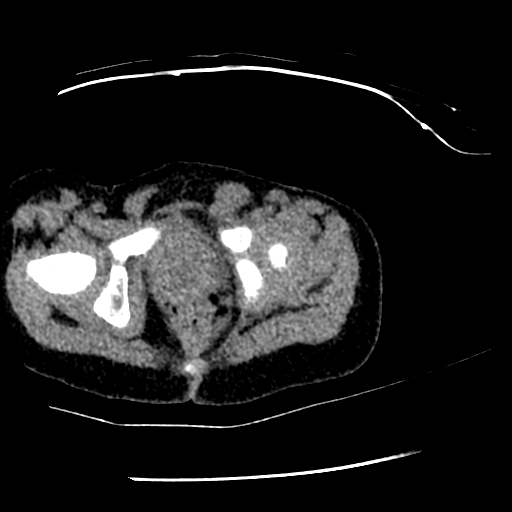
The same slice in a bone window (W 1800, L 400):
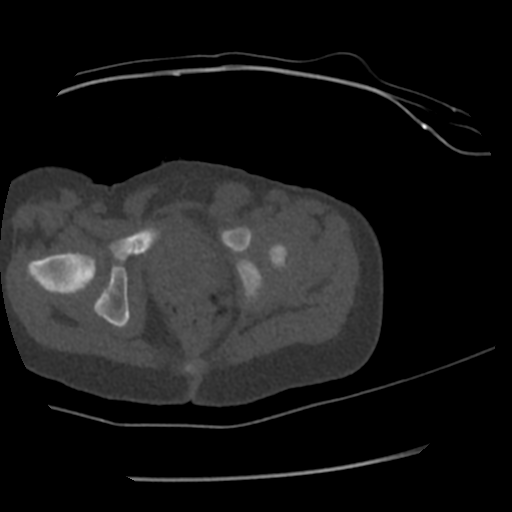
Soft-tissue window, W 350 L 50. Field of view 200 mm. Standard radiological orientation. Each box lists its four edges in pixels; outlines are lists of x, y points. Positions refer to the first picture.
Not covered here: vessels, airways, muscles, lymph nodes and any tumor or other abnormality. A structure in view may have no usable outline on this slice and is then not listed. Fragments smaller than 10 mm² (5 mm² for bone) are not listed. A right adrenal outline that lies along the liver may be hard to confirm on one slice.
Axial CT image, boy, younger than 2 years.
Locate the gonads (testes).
Outline (146, 184) (156, 185) (157, 191) (147, 200) (143, 211) (138, 216) (132, 216) (125, 213) (123, 210) (123, 205) (128, 195) (134, 190); outline (229, 181) (236, 182) (245, 187) (249, 191) (248, 200) (246, 203) (238, 208) (224, 205) (216, 199) (215, 194) (217, 189) (221, 185).
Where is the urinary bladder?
Outline (176, 235) (189, 236) (204, 244) (212, 254) (217, 270) (212, 280) (202, 287) (163, 295) (154, 289) (149, 280) (148, 261) (153, 250) (161, 241).
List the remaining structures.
Right proximal femur: outline (68, 252) (87, 254) (94, 260) (94, 275) (83, 289) (68, 294) (54, 293) (44, 289) (30, 275) (28, 264) (31, 260) (43, 259) (51, 255)
Rectum: outline (208, 286) (220, 286) (227, 292) (230, 299) (229, 318) (222, 332) (211, 344) (198, 352) (188, 353) (166, 317) (164, 304) (170, 298)
Left femoral head: left=267, top=243, right=286, bottom=268
Other bones: outline (113, 265) (122, 266) (125, 269) (127, 276) (129, 319) (122, 327) (118, 327) (110, 323) (99, 316) (93, 309) (95, 301) (104, 288) (108, 285); outline (146, 228) (153, 228) (158, 232) (158, 234) (151, 246) (144, 253) (140, 253) (137, 255) (130, 254) (122, 262) (120, 262) (118, 259) (114, 257) (109, 247) (112, 243); left=221, top=227, right=251, bottom=252; left=236, top=259, right=261, bottom=298
Skin surface: outline (172, 162) (217, 164) (314, 190) (350, 206) (363, 217) (379, 248) (383, 299) (375, 344) (356, 369) (336, 379) (295, 387) (237, 405) (156, 405) (110, 399) (81, 391) (39, 373) (26, 362) (1, 309) (5, 304) (0, 271) (5, 208) (1, 204) (12, 187) (24, 175) (44, 168) (61, 168) (111, 183)